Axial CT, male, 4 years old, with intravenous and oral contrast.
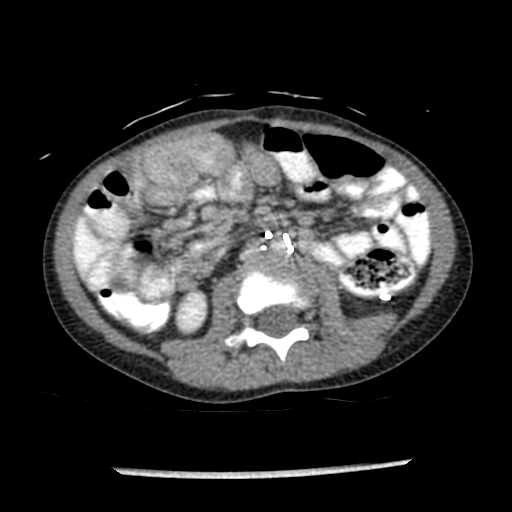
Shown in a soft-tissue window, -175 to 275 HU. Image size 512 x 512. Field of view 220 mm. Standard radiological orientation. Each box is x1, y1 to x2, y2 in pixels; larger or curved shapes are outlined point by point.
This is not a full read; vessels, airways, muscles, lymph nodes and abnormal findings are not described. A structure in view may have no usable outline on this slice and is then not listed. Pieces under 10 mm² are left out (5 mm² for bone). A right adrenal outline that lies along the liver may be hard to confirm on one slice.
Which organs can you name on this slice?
Small intestine, large intestine and right kidney.
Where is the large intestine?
At x1=97 y1=285 x2=173 y2=334; x1=129 y1=232 x2=156 y2=258; outline [236, 120, 263, 120, 280, 125, 273, 126, 267, 129, 258, 140, 248, 141, 243, 146, 243, 152, 240, 158, 237, 156, 235, 149, 230, 141, 223, 134, 214, 131, 209, 131, 220, 125]; outline [285, 126, 310, 130, 316, 132, 338, 134, 354, 138, 368, 145, 380, 153, 387, 160, 387, 164, 383, 169, 372, 177, 365, 178, 348, 175, 336, 180, 327, 180, 321, 175, 316, 167, 316, 165, 314, 163, 300, 134, 291, 127, 286, 127]; outline [376, 246, 390, 248, 407, 257, 415, 268, 415, 279, 412, 284, 394, 293, 382, 291, 372, 297, 357, 295, 341, 284, 338, 271, 362, 253].
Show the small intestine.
Outline [273, 128, 287, 129, 299, 136, 312, 165, 328, 184, 353, 178, 373, 180, 391, 166, 397, 169, 427, 208, 429, 252, 424, 265, 418, 268, 407, 254, 381, 242, 373, 243, 339, 265, 312, 257, 308, 253, 315, 241, 368, 227, 378, 218, 375, 215, 357, 216, 351, 207, 356, 202, 340, 194, 333, 194, 324, 202, 301, 201, 283, 177, 281, 183, 274, 187, 255, 186, 252, 201, 248, 203, 186, 201, 167, 207, 143, 207, 144, 222, 133, 227, 126, 240, 127, 246, 138, 256, 135, 260, 138, 264, 161, 267, 166, 260, 178, 257, 193, 241, 227, 238, 182, 265, 182, 269, 172, 276, 172, 294, 145, 300, 136, 286, 126, 286, 119, 278, 100, 284, 95, 291, 81, 279, 72, 258, 74, 224, 86, 194, 104, 172, 146, 147, 199, 132, 219, 135, 240, 161, 248, 145, 260, 142].
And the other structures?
- Right kidney: x1=177 y1=292 x2=205 y2=333
- Bones: outline [300, 327, 303, 327, 307, 330, 307, 339, 296, 340, 288, 348, 285, 358, 283, 360, 270, 345, 263, 342, 250, 346, 248, 345, 245, 339, 238, 341, 233, 345, 228, 345, 225, 341, 232, 336, 238, 336, 246, 328, 251, 328, 256, 331, 260, 331, 270, 337, 279, 339, 286, 336, 292, 330]; outline [250, 273, 259, 277, 270, 277, 275, 281, 284, 284, 288, 283, 294, 285, 296, 289, 296, 296, 305, 303, 298, 306, 293, 301, 288, 303, 275, 303, 265, 306, 253, 313, 248, 314, 244, 312, 239, 306, 237, 299, 240, 295, 242, 283]
- Skin surface: outline [269, 104, 307, 106, 337, 114, 398, 144, 419, 159, 452, 197, 467, 227, 472, 253, 467, 291, 451, 320, 426, 346, 400, 365, 367, 381, 340, 389, 283, 393, 236, 404, 204, 404, 174, 397, 106, 365, 78, 345, 63, 328, 51, 306, 43, 275, 43, 245, 48, 222, 56, 203, 73, 179, 102, 154, 136, 132, 172, 116, 201, 108]